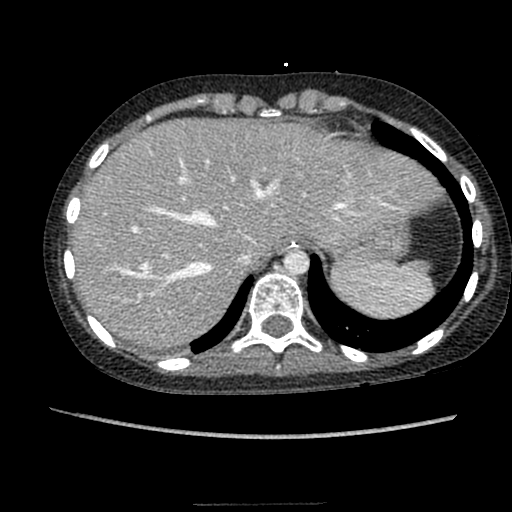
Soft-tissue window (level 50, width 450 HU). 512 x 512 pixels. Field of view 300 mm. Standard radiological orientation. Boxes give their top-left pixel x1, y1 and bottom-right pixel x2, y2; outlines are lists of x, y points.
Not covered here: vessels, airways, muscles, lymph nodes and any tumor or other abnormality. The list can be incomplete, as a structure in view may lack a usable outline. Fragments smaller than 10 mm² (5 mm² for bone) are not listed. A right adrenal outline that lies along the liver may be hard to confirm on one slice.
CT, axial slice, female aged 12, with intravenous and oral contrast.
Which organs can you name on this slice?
Spinal canal, right lung, left lung, esophagus, liver, spleen and stomach.
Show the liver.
Outline [180, 118, 253, 118, 305, 124, 332, 140, 381, 147, 407, 156, 430, 172, 444, 192, 431, 207, 332, 253, 325, 252, 307, 237, 282, 236, 243, 278, 224, 313, 207, 330, 170, 347, 136, 347, 104, 327, 84, 298, 74, 260, 78, 211, 97, 170, 116, 148, 149, 126]; 177.5 cm².
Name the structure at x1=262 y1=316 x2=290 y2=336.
Spinal canal.
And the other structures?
- Right lung: outline [248, 279, 251, 281, 251, 284, 245, 296, 245, 301, 243, 303, 241, 311, 231, 328, 213, 345, 201, 351, 195, 351, 192, 348, 192, 343, 195, 340, 201, 338, 205, 334, 207, 334, 220, 322, 228, 311, 242, 285]; 3.6 cm²
- Left lung: outline [376, 122, 387, 124, 412, 138, 443, 165, 465, 198, 471, 219, 471, 270, 457, 302, 430, 331, 402, 347, 387, 351, 367, 351, 347, 345, 335, 339, 321, 325, 308, 297, 312, 258, 317, 257, 325, 284, 344, 306, 371, 320, 399, 320, 421, 310, 452, 281, 462, 262, 464, 228, 452, 195, 439, 178, 415, 157, 385, 145, 372, 130]; 26.8 cm²
- Esophagus: x1=282 y1=237 x2=301 y2=251
- Spleen: outline [361, 251, 398, 264, 415, 259, 428, 262, 433, 296, 413, 311, 393, 318, 377, 318, 356, 309, 335, 290, 330, 281, 330, 270, 337, 261]; 17.9 cm²
- Stomach: x1=360 y1=222 x2=410 y2=258; 4.1 cm²
- Bones: x1=64 y1=251 x2=74 y2=278; x1=66 y1=198 x2=79 y2=222; outline [88, 316, 93, 317, 106, 330, 114, 343, 113, 346, 108, 345, 98, 337, 89, 324]; x1=89 y1=144 x2=108 y2=167; x1=159 y1=357 x2=188 y2=370; outline [275, 273, 294, 280, 300, 290, 304, 301, 300, 321, 305, 331, 321, 345, 318, 352, 299, 342, 289, 343, 277, 352, 264, 343, 253, 343, 239, 351, 234, 351, 232, 345, 247, 335, 251, 329, 252, 318, 249, 308, 256, 284, 266, 275] with a hole [273, 313, 287, 316, 293, 322, 293, 329, 280, 338, 274, 338, 260, 329, 260, 323]; x1=261 y1=110 x2=279 y2=116; x1=342 y1=346 x2=366 y2=362; outline [413, 128, 435, 143, 445, 154, 446, 158, 444, 160, 440, 159, 425, 147, 412, 133]; outline [437, 330, 441, 330, 442, 335, 433, 345, 419, 353, 413, 353, 418, 347, 418, 342, 421, 339]; x1=460 y1=176 x2=475 y2=201; x1=464 y1=273 x2=477 y2=300; x1=472 y1=220 x2=482 y2=246
- Skin surface: outline [278, 72, 347, 72, 386, 80, 426, 100, 459, 131, 485, 167, 510, 220, 510, 299, 497, 328, 476, 351, 444, 367, 408, 379, 326, 391, 185, 395, 145, 389, 103, 373, 78, 350, 66, 332, 44, 271, 44, 228, 62, 175, 90, 135, 121, 104, 151, 86, 198, 74, 271, 75]